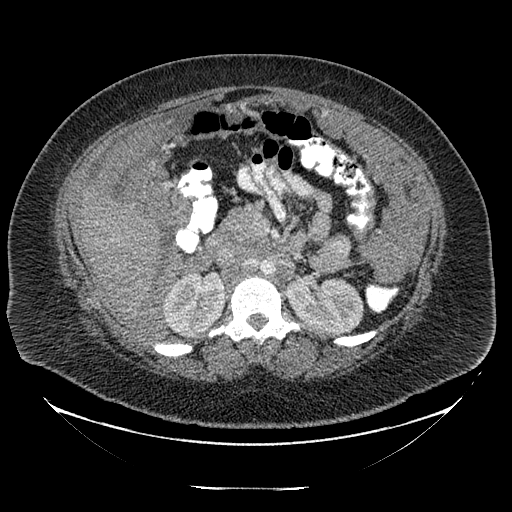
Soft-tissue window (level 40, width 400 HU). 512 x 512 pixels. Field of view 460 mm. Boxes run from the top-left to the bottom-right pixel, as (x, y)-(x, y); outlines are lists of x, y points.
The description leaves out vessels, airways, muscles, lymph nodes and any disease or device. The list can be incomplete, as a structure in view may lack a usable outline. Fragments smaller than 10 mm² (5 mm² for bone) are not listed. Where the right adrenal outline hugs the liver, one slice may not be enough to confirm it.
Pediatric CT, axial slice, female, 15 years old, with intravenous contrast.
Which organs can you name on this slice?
Liver, right kidney, large intestine, duodenum, pancreas, small intestine, spinal canal and left kidney.
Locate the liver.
Outline (91, 179) (109, 196) (155, 225) (161, 233) (159, 257) (150, 288) (138, 316) (131, 323) (110, 308) (80, 238) (80, 195).
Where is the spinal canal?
Outline (253, 313) (261, 313) (266, 317) (266, 322) (263, 327) (255, 329) (248, 323) (247, 319).
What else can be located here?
- Right kidney: outline (190, 271) (196, 271) (200, 274) (215, 271) (224, 285) (222, 312) (207, 330) (193, 337) (185, 336) (171, 328) (163, 313) (163, 302) (167, 293) (182, 275)
- Large intestine: outline (195, 158) (206, 160) (210, 166) (213, 179) (208, 183) (218, 197) (219, 209) (213, 231) (201, 237) (195, 251) (191, 255) (187, 255) (175, 244) (174, 232) (188, 222) (191, 216) (191, 203) (178, 190) (176, 177) (178, 171) (187, 168) (189, 161); outline (199, 107) (223, 110) (234, 119) (266, 107) (304, 114) (361, 164) (377, 190) (377, 224) (372, 233) (361, 242) (356, 238) (345, 223) (351, 211) (351, 201) (345, 188) (304, 167) (296, 147) (290, 142) (267, 133) (235, 133) (208, 138) (185, 136) (188, 121); outline (369, 282) (380, 285) (400, 285) (402, 287) (402, 289) (392, 299) (387, 311) (383, 314) (373, 312) (369, 308) (365, 300) (364, 288) (366, 284)
- Duodenum: outline (221, 224) (224, 232) (229, 237) (239, 242) (254, 242) (266, 238) (269, 239) (269, 242) (256, 253) (250, 256) (238, 256) (234, 248) (228, 242) (221, 243) (211, 252) (209, 252) (206, 250) (204, 242)
- Pancreas: outline (238, 207) (250, 207) (257, 212) (251, 224) (253, 233) (248, 239) (245, 240) (239, 240) (234, 238) (229, 235) (224, 228) (224, 220) (226, 215) (230, 210)
- Small intestine: outline (263, 136) (276, 138) (290, 146) (295, 156) (293, 171) (333, 197) (330, 233) (341, 230) (348, 235) (352, 242) (349, 254) (352, 265) (315, 272) (307, 261) (317, 248) (315, 244) (305, 247) (297, 256) (288, 252) (290, 237) (297, 230) (306, 229) (318, 208) (315, 203) (302, 198) (289, 199) (286, 204) (287, 221) (279, 223) (259, 196) (237, 187) (238, 159) (247, 154) (251, 146) (259, 145)
- Left kidney: outline (327, 278) (335, 278) (352, 286) (362, 303) (360, 321) (353, 328) (343, 333) (320, 331) (309, 326) (297, 316) (287, 298) (287, 286) (291, 282) (298, 281) (309, 288) (317, 303) (322, 304) (327, 298) (322, 289) (323, 282)
- Bones: outline (157, 344) (183, 344) (190, 346) (191, 349) (188, 352) (180, 355) (169, 356) (158, 352) (155, 349) (155, 346); outline (255, 277) (266, 280) (276, 289) (280, 295) (282, 318) (286, 322) (298, 324) (299, 329) (291, 329) (279, 339) (272, 335) (265, 337) (261, 342) (260, 339) (253, 335) (242, 337) (237, 341) (223, 331) (210, 336) (209, 333) (212, 330) (221, 326) (225, 327) (232, 320) (231, 298) (236, 287) (244, 280) with a hole (257, 311) (263, 313) (269, 320) (257, 332) (246, 322) (246, 319); outline (369, 332) (375, 333) (368, 340) (355, 345) (349, 346) (339, 344) (335, 341) (337, 338) (345, 336) (357, 336)
- Skin surface: outline (211, 54) (292, 54) (343, 64) (397, 89) (440, 127) (474, 177) (490, 226) (496, 329) (488, 353) (475, 370) (394, 407) (353, 421) (297, 429) (217, 429) (164, 421) (104, 401) (22, 357) (7, 314) (7, 238) (17, 195) (36, 157) (60, 124) (77, 107) (107, 86) (166, 62)